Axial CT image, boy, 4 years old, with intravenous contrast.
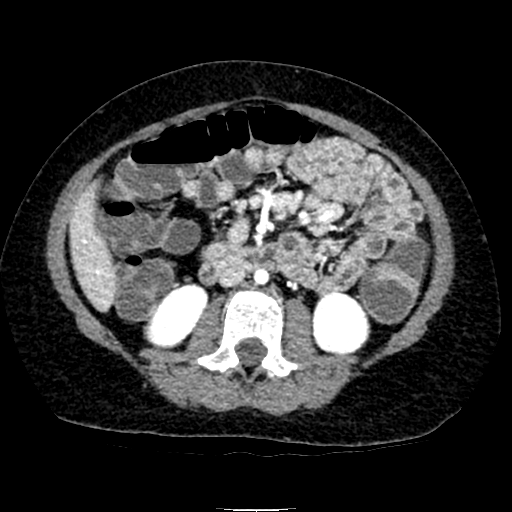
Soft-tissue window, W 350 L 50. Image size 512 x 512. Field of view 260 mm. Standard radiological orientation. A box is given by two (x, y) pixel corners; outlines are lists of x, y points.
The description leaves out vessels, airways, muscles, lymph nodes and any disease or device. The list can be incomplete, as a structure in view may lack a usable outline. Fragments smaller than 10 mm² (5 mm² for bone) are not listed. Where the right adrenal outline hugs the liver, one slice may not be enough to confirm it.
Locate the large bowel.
Outline (258, 104) (278, 104) (299, 112) (318, 127) (317, 138) (307, 147) (296, 150) (282, 150) (260, 143) (247, 145) (206, 167) (173, 193) (144, 202) (142, 208) (153, 218) (176, 218) (197, 223) (201, 237) (196, 246) (184, 254) (162, 248) (143, 254) (147, 258) (158, 257) (174, 262) (175, 282) (145, 318) (139, 321) (123, 319) (115, 308) (116, 256) (97, 222) (97, 203) (103, 185) (119, 161) (137, 144) (190, 120); outline (414, 236) (423, 237) (429, 248) (427, 266) (419, 292) (410, 310) (399, 322) (383, 324) (367, 311) (360, 300) (358, 295) (360, 278) (365, 269) (372, 262) (383, 258) (395, 243).
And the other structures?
- Liver: outline (100, 175) (102, 180) (95, 201) (95, 224) (109, 252) (115, 276) (115, 289) (105, 311) (98, 309) (84, 293) (74, 270) (70, 249) (70, 224) (76, 201) (85, 188)
- Duodenum: outline (271, 243) (279, 245) (283, 251) (281, 264) (276, 271) (267, 268) (260, 268) (248, 272) (229, 267) (224, 269) (212, 284) (206, 284) (201, 281) (200, 269) (209, 259) (222, 256) (234, 250) (260, 247)
- Small bowel: outline (328, 136) (347, 138) (369, 152) (383, 155) (405, 179) (411, 195) (422, 205) (424, 216) (415, 224) (412, 235) (403, 239) (389, 238) (384, 252) (368, 260) (349, 288) (321, 294) (281, 273) (285, 251) (278, 236) (294, 229) (312, 245) (320, 239) (334, 239) (340, 240) (342, 249) (346, 250) (365, 228) (354, 204) (347, 203) (343, 214) (325, 233) (315, 236) (308, 227) (312, 217) (307, 209) (303, 207) (295, 213) (277, 213) (270, 207) (270, 200) (276, 192) (290, 192) (301, 202) (310, 189) (285, 165) (264, 169) (252, 179) (238, 184) (234, 196) (221, 201) (216, 207) (199, 207) (193, 198) (182, 194) (182, 188) (205, 170) (250, 146) (260, 145) (289, 153) (305, 149); outline (240, 213) (246, 214) (249, 217) (249, 232) (245, 242) (241, 246) (231, 249) (225, 253) (202, 260) (199, 256) (199, 252) (202, 246) (208, 242) (220, 240) (223, 238) (226, 235) (233, 218)
- Right kidney: outline (185, 285) (199, 286) (206, 293) (207, 300) (200, 316) (189, 332) (176, 344) (163, 347) (151, 343) (145, 336) (145, 327) (150, 316) (169, 293)
- Left kidney: outline (333, 293) (344, 294) (355, 300) (362, 308) (368, 322) (368, 333) (365, 341) (358, 348) (347, 353) (337, 353) (323, 349) (319, 346) (314, 336) (313, 320) (316, 306) (323, 297)
- Bone: outline (238, 292) (263, 294) (275, 300) (280, 308) (281, 356) (297, 366) (286, 375) (270, 375) (271, 371) (262, 366) (262, 360) (267, 355) (268, 348) (255, 335) (243, 337) (234, 345) (238, 362) (233, 367) (221, 371) (198, 363) (198, 358) (213, 354) (220, 347) (227, 305)
- Body surface (skin): outline (221, 60) (292, 64) (326, 72) (367, 88) (401, 109) (423, 128) (463, 180) (485, 230) (493, 258) (499, 292) (499, 330) (489, 358) (469, 395) (458, 410) (433, 431) (400, 443) (354, 447) (318, 447) (242, 437) (118, 433) (83, 427) (63, 419) (36, 385) (22, 358) (1, 300) (0, 271) (1, 241) (31, 182) (61, 141) (114, 96) (160, 74)